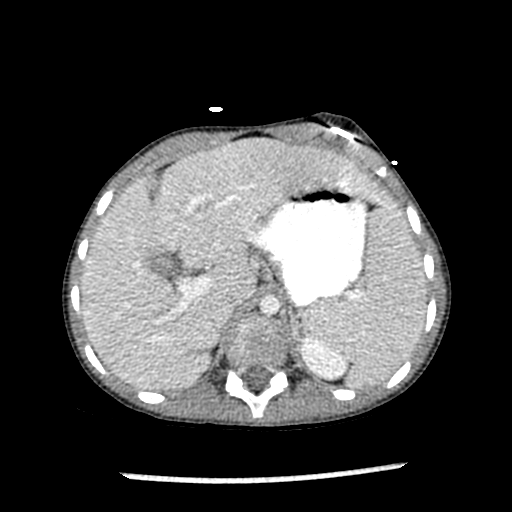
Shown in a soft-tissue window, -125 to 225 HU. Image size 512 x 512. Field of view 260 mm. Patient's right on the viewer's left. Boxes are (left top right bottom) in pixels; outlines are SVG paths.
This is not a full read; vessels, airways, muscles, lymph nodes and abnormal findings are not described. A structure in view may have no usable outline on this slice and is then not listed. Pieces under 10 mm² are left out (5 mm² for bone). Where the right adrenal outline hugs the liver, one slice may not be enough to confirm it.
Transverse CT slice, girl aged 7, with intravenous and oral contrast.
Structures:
Spinal canal at (242 366 270 385). Liver: outline M252 137L318 147L339 154L369 175L389 194L391 201L375 203L353 191L332 185L301 187L275 200L261 214L251 234L255 270L253 293L223 324L203 373L192 384L176 391L133 387L102 361L90 343L84 325L82 278L98 226L117 197L133 182L160 172L189 154Z. Spleen at outline M383 207H391L401 216L419 253L425 277L426 316L420 338L407 359L383 381L354 389L344 383L352 360L320 339L307 335L301 317L313 304L338 299L358 303L364 300L362 283L368 260L369 221L372 214Z. The stomach is at (154 257 177 275); outline M318 186L345 190L367 203L364 266L359 279L342 293L294 309L266 258L253 248L252 238L259 220L275 202L298 190Z. Left adrenal gland: (289 309 298 337). Left kidney at (300 337 348 382). Skeleton at (71 286 79 310); (78 239 88 259); (85 345 105 373); (96 191 112 214); (138 391 164 403); outline M231 371L242 381V387L255 396H259L270 387V380L278 372H282L285 375L287 385L280 392L273 395L267 401L261 416L254 417L250 406L242 398L231 395L226 389L228 374Z; (333 389 354 400); (387 362 410 387); (407 207 420 233); (423 254 433 278); (425 300 435 330). The outer skin contour is at outline M319 113L348 118L372 139L393 163L437 235L449 271L451 300L443 336L425 370L407 390L391 401L347 421L329 425L235 428L177 423L144 415L115 400L89 377L78 361L68 338L62 310V285L70 249L97 193L130 157L150 142L175 130L216 124H266Z.